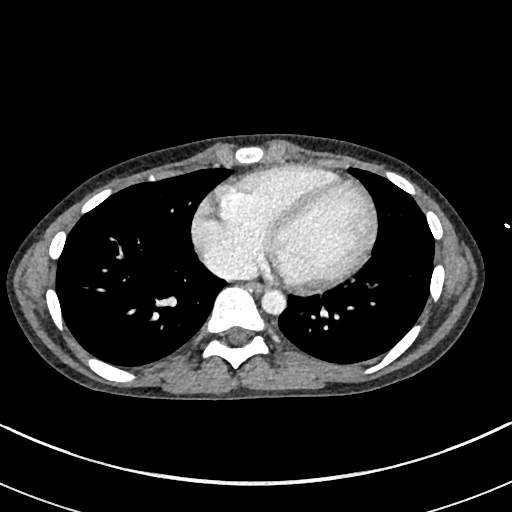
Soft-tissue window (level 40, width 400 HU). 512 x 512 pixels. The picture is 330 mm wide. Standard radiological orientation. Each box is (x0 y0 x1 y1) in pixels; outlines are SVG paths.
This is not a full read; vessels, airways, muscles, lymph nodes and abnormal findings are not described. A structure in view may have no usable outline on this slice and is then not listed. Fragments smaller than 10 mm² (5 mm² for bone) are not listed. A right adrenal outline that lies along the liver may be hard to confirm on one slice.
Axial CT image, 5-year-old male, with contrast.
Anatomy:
Right lung at outline M215 168L229 173L201 199L189 227L197 258L208 271L224 281L207 317L180 346L148 363L118 365L95 356L70 331L56 292L58 260L71 230L86 213L125 188Z with a hole M170 295L178 300L174 307L156 308L153 305L156 298Z with a hole M154 310L160 314L156 321L150 319Z; 94.9 cm². The heart is at outline M287 163L332 168L351 176L365 189L374 210L375 234L363 264L334 285L310 293H295L256 281L228 279L212 272L199 257L192 238L194 216L200 204L217 186L233 176Z; 78.8 cm². The spinal canal is at (227 327 246 345). The esophagus is at (247 282 265 291). Left lung at outline M354 169L388 180L413 199L433 237V258L427 298L404 335L373 357L341 363L322 359L301 349L283 333L278 319L288 307L290 297L320 299L352 286L368 265L378 238V210L368 189L352 173Z with a hole M363 281L377 282L379 286L369 290L362 285Z with a hole M348 303L355 307L351 313L345 309Z with a hole M322 305L330 314L327 321L319 317Z with a hole M334 311L340 315L338 321L331 317Z; 57.5 cm². Bones: outline M48 290H52L57 297L60 309L61 328L53 320L48 308L46 301V293Z; outline M59 232H63L65 237L60 245L58 256L56 258H53L49 253V247L54 236Z; outline M104 190H109L110 192L102 201L91 209L87 211H82L84 204L89 199Z; outline M91 359L98 360L127 372L131 374L133 377L128 381H114L106 379L96 373L90 367L89 361Z; outline M256 336L261 337L267 347V352L255 353L246 358L235 368L225 358L219 355L212 354L205 357L203 354L208 345L213 341H216L228 348H242L249 344Z; (208 288 263 331); (236 148 262 162); outline M416 326L419 327V330L414 340L396 358L379 369L371 372H366L368 369L379 364L389 352Z; outline M388 172L400 176L409 182L413 187L414 192L410 193L394 183L388 177Z; (427 212 442 238); (430 266 444 300). Skin surface: outline M245 134H301L358 144L396 158L429 182L468 229L484 267L481 295L457 339L433 363L405 379L370 391L323 397L152 399L91 389L59 372L30 343L14 315L7 294L8 269L26 237L72 191L116 164L189 142Z.